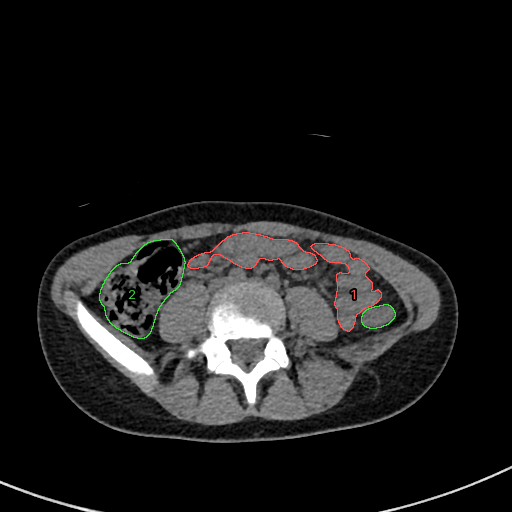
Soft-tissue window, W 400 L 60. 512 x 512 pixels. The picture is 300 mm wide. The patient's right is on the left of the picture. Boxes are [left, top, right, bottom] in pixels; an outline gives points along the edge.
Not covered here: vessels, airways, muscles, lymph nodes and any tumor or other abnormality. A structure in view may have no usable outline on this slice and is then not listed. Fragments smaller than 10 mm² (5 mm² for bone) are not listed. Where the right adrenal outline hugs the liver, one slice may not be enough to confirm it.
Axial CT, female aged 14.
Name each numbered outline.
1: small bowel
2: large bowel
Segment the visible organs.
| Label | Position |
|---|---|
| Large bowel | outline 160,239 172,239 180,249 185,261 181,281 159,307 150,333 144,338 133,337 109,322 99,300 100,289 116,265 129,262 144,244; [361, 304, 395, 328]; area 21.0 cm² |
| Small bowel | outline 242,232 260,234 273,239 292,240 304,251 314,254 317,261 315,264 303,269 292,269 285,266 278,258 272,260 260,258 253,267 245,268 219,254 214,254 206,266 198,268 187,266 189,260 194,256 209,252 227,236; outline 314,243 341,246 349,251 353,259 359,258 364,261 369,267 365,275 372,282 371,290 378,289 381,292 381,297 376,303 366,307 356,315 353,327 349,331 340,326 337,319 337,309 334,305 337,290 336,274 339,272 347,273 349,269 344,263 329,262 324,259 311,248 310,246; area 18.9 cm² |
| Bone | outline 78,303 81,304 100,325 146,362 152,372 150,374 146,374 132,371 111,356 82,326 77,315; outline 227,302 235,304 239,315 243,318 251,318 259,324 268,326 271,335 282,343 287,357 287,364 284,367 280,366 270,370 259,378 255,385 255,399 252,403 248,401 242,382 232,374 216,373 211,370 208,367 208,359 201,350 202,345 213,333 210,328 214,312 with a hole 239,337 270,338 264,350 265,357 247,374 231,362 230,353 224,344 229,338 |
| Body surface (skin) | outline 208,200 280,202 312,208 402,242 436,262 455,292 457,330 449,358 430,388 403,411 375,423 269,441 217,443 133,435 112,429 83,412 55,380 40,344 37,301 47,266 59,251 79,238 164,208 |